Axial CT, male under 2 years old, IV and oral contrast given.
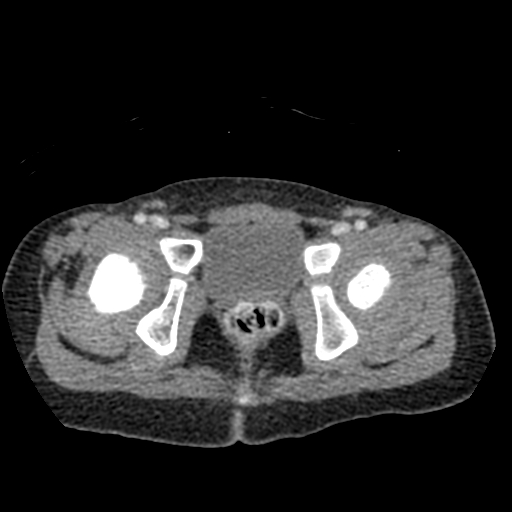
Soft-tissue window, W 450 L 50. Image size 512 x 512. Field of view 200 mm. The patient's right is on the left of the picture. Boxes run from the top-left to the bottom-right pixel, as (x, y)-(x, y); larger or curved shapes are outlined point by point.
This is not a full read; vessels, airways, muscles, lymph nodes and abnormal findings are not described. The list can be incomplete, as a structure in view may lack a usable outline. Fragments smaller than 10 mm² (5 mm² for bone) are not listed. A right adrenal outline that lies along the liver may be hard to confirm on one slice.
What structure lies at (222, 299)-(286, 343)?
Rectum.
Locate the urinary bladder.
Outline (272, 223) (296, 224) (306, 240) (303, 249) (306, 274) (289, 295) (279, 298) (243, 291) (208, 297) (202, 284) (202, 239) (205, 232) (220, 224).
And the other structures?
- Right proximal femur: outline (112, 251) (124, 253) (139, 264) (147, 278) (147, 289) (136, 306) (119, 313) (104, 315) (93, 309) (87, 296) (87, 288) (101, 258)
- Left proximal femur: (346, 263)-(391, 309)
- Other bones: outline (172, 278) (183, 280) (186, 286) (178, 316) (176, 345) (173, 351) (167, 355) (161, 356) (136, 333) (136, 328) (139, 321) (145, 315) (162, 304); (159, 238)-(202, 273); (304, 243)-(340, 275); (311, 285)-(358, 360)
- Skin surface: outline (216, 176) (273, 178) (319, 186) (409, 214) (448, 234) (465, 252) (477, 274) (493, 328) (489, 358) (471, 391) (457, 403) (435, 411) (375, 416) (282, 441) (212, 448) (95, 433) (63, 421) (42, 396) (22, 359) (1, 306) (4, 301) (1, 271) (24, 236) (50, 216) (78, 206) (128, 198) (183, 180)